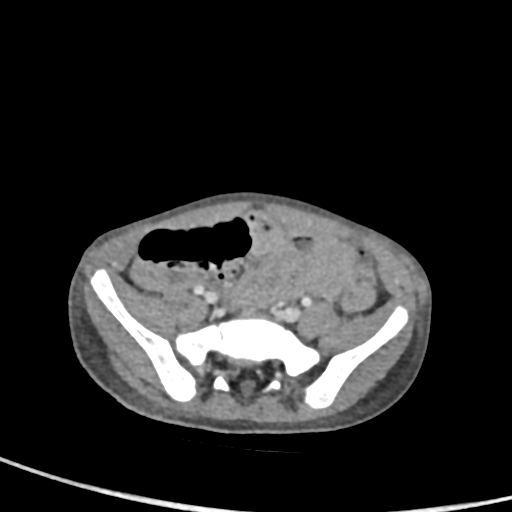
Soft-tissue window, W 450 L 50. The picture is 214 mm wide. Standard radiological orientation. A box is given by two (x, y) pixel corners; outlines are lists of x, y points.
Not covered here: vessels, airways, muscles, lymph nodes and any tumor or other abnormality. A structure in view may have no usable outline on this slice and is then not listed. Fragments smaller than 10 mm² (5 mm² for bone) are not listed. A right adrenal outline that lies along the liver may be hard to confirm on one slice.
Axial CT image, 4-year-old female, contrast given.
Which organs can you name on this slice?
Large intestine and small intestine.
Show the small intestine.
Outline (284, 225) (324, 232) (353, 245) (353, 265) (337, 299) (330, 301) (302, 293) (292, 301) (277, 301) (258, 309) (229, 309) (227, 295) (240, 276) (244, 261) (250, 255) (266, 256) (274, 252) (286, 238).
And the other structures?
- Large intestine: outline (255, 208) (264, 210) (279, 225) (284, 237) (272, 251) (246, 256) (237, 275) (213, 287) (195, 283) (163, 290) (146, 290) (130, 279) (129, 270) (138, 240) (150, 228) (208, 224); (339, 247)-(377, 312)
- Bones: outline (101, 269) (106, 272) (126, 311) (146, 329) (167, 340) (177, 362) (191, 375) (195, 382) (195, 393) (190, 399) (180, 401) (174, 399) (166, 391) (145, 350) (100, 299) (91, 279) (96, 271); outline (238, 319) (264, 319) (281, 326) (303, 345) (316, 351) (318, 361) (292, 376) (279, 358) (256, 361) (234, 358) (210, 349) (203, 361) (194, 365) (177, 349) (176, 339) (181, 334); (214, 376)-(228, 390); (267, 380)-(279, 389); outline (398, 306) (407, 312) (407, 320) (397, 333) (369, 354) (350, 372) (329, 405) (321, 408) (310, 406) (305, 400) (306, 389) (325, 371) (331, 359) (338, 354) (363, 344) (374, 336)
- Skin surface: outline (233, 192) (270, 193) (315, 204) (387, 236) (418, 262) (427, 278) (431, 297) (427, 346) (412, 383) (387, 409) (356, 425) (327, 432) (292, 435) (213, 433) (139, 415) (103, 390) (84, 369) (71, 339) (68, 298) (74, 272) (88, 247) (115, 228) (153, 218) (201, 198)